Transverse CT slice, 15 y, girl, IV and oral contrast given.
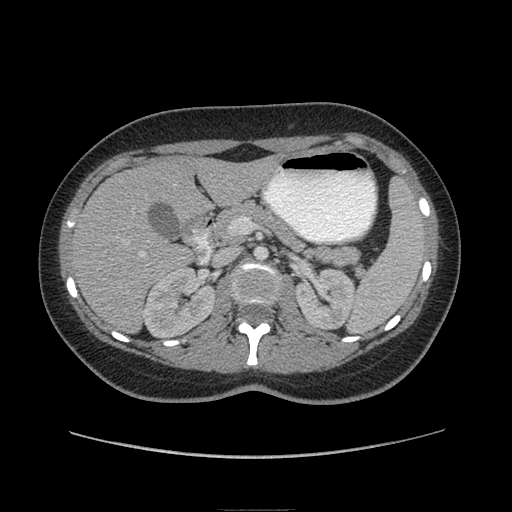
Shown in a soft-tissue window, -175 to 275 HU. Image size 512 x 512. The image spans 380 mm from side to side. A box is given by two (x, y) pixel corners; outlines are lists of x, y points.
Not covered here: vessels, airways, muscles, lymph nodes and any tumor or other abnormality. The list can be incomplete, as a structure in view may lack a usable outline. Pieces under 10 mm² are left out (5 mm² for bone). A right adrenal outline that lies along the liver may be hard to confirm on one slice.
Structures:
Vertebral canal: outline (250, 304) (260, 304) (267, 309) (267, 317) (260, 324) (253, 325) (245, 321) (243, 312) (246, 306)
Liver: outline (278, 153) (279, 157) (254, 193) (232, 204) (215, 207) (184, 220) (175, 206) (167, 201) (156, 200) (147, 205) (145, 218) (152, 231) (162, 240) (186, 246) (193, 257) (189, 262) (165, 272) (151, 284) (143, 301) (141, 326) (135, 333) (114, 327) (91, 309) (76, 277) (72, 236) (84, 206) (105, 180) (163, 156) (191, 155) (244, 163)
Gallbladder: outline (155, 203) (168, 204) (175, 210) (180, 225) (180, 233) (177, 237) (168, 240) (157, 233) (152, 227) (148, 219) (147, 210) (152, 204)
Spleen: outline (394, 176) (402, 178) (410, 188) (421, 219) (421, 262) (411, 289) (396, 310) (375, 327) (361, 333) (350, 333) (346, 324) (356, 288) (388, 245) (393, 219) (389, 187)
Stomach: outline (327, 150) (356, 152) (375, 175) (377, 214) (369, 231) (354, 241) (308, 241) (261, 197) (264, 185) (281, 160)
Pancreas: outline (245, 201) (255, 202) (269, 210) (296, 237) (310, 247) (345, 248) (354, 246) (358, 248) (360, 256) (355, 263) (346, 266) (333, 265) (314, 259) (288, 246) (261, 222) (250, 215) (241, 215) (231, 220) (228, 226) (228, 241) (224, 244) (214, 243) (212, 241) (212, 232) (220, 215) (228, 208)
Duodenum: outline (208, 215) (211, 215) (213, 217) (213, 220) (206, 231) (207, 237) (211, 244) (210, 261) (209, 263) (198, 265) (198, 252) (194, 246) (184, 242) (183, 234) (192, 223)
Right kidney: outline (185, 267) (191, 268) (200, 281) (213, 289) (213, 306) (203, 320) (184, 333) (172, 337) (156, 337) (145, 323) (148, 294) (160, 279)
Left kidney: outline (325, 269) (342, 272) (354, 286) (350, 310) (345, 321) (331, 329) (322, 329) (307, 321) (296, 299) (296, 284) (315, 282) (319, 279) (319, 273)
Bone: (67, 278)-(77, 296); (112, 331)-(128, 341); (164, 340)-(178, 346); outline (242, 322) (245, 322) (253, 329) (255, 329) (261, 323) (266, 323) (270, 327) (269, 330) (263, 334) (258, 341) (255, 356) (257, 362) (255, 364) (251, 365) (247, 363) (250, 346) (248, 336) (239, 330) (239, 326); (244, 264)-(258, 268); (343, 336)-(358, 342); (385, 315)-(399, 329); (419, 198)-(429, 215); (422, 262)-(430, 280)
Body surface (skin): outline (296, 102) (333, 102) (375, 114) (408, 138) (443, 182) (457, 219) (461, 256) (453, 299) (427, 351) (410, 372) (390, 388) (347, 403) (299, 403) (261, 391) (244, 391) (210, 401) (165, 403) (139, 399) (114, 388) (89, 369) (65, 343) (54, 327) (42, 298) (38, 275) (40, 234) (48, 205) (60, 183) (96, 143) (138, 118) (198, 106) (251, 107)